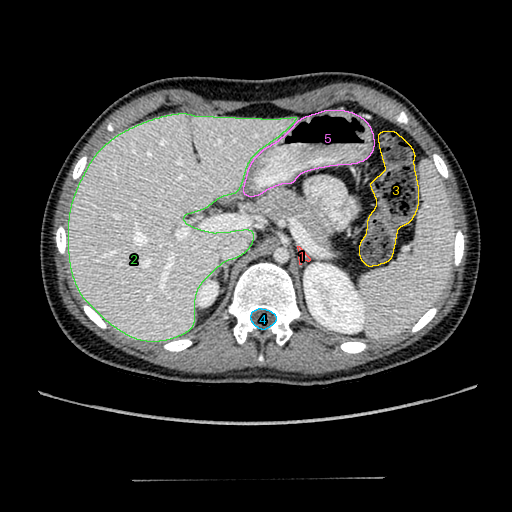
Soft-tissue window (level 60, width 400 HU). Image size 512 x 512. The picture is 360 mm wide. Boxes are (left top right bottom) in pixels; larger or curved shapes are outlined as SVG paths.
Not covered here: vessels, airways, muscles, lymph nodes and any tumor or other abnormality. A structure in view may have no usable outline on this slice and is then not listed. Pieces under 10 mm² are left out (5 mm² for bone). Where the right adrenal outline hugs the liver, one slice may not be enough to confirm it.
CT, axial slice, male aged 15, with intravenous and oral contrast.
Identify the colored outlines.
1: left adrenal gland
2: liver
3: large intestine
4: spinal canal
5: stomach
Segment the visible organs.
Liver: outline M178 113L296 119L250 159L235 193L224 195L207 207L184 216L187 224L209 232L251 230L253 240L244 253L223 262L201 283L194 300V322L188 331L166 340L146 341L131 337L111 325L80 294L69 262V212L84 172L106 143L138 124Z
Right kidney: (196 279 219 308)
Right adrenal gland: outline M228 262L229 267L224 289L225 272L223 269L211 277Z
Pancreas: outline M277 188L290 190L304 200L319 227L329 240L327 251L310 236L303 224L297 218L284 217L276 220L259 213L244 211L238 205L244 201L252 202L267 192Z
Stomach: outline M324 110H344L363 118L373 133L374 146L370 155L357 163L305 171L293 182L276 185L258 195L244 194V182L253 159L298 120Z
Spinal canal: (250 308 276 329)
Left adrenal gland: (297 246 310 264)
Small intestine: (303 174 361 232)
Left kidney: outline M318 261L337 267L352 283L364 310V325L358 332L348 334L332 331L321 326L311 315L306 303L303 273L308 265Z
Spleen: outline M423 158L431 161L447 191L454 229L451 275L439 301L408 329L390 337L374 339L365 332L367 310L357 279L410 250L422 203L418 163Z
Large intestine: outline M382 131L396 132L413 149L418 205L412 219L397 230L391 258L384 263L368 266L360 258L359 245L366 233L368 217L376 205L370 183L385 169L378 142V134Z
Skeleton: (56 227 66 253); (73 157 86 178); outline M86 305L89 306L101 318L106 325L104 328L100 327L86 314L84 311V306Z; (165 339 191 351); outline M260 263L272 264L285 271L291 280L295 304L300 313L288 324L292 333L281 345L276 341L277 335L270 329L276 321V316L265 307H259L250 314V321L255 328L246 333V338L242 343H239L234 335L233 329L238 320L229 309L237 283L245 271Z; (341 341 365 353); (397 112 407 122); outline M432 308L436 310L434 316L423 327L416 331H412V328L420 318Z; (433 154 448 177); (454 232 463 264)
Outer skin contour: outline M314 72L360 74L390 86L425 117L457 160L477 213L479 265L469 305L454 331L431 352L386 372L345 383L308 387L238 382L196 386L195 383L160 379L113 367L82 352L60 328L48 303L40 265V235L44 211L56 177L89 126L128 92L163 78L209 76L263 80Z